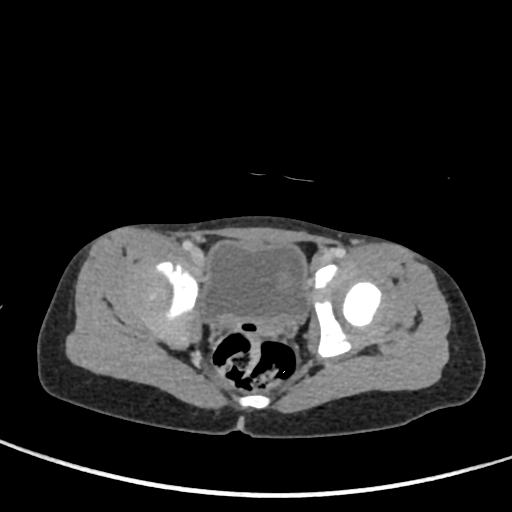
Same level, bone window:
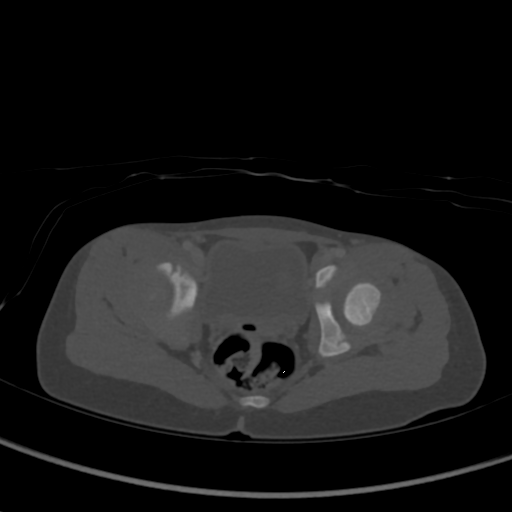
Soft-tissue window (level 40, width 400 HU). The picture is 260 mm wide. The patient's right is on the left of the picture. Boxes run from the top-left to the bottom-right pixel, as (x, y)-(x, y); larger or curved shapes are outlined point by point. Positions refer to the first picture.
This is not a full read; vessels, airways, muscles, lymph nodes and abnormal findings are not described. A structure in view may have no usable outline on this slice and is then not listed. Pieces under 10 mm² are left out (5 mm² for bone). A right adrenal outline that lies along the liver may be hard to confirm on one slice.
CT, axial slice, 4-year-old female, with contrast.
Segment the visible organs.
Head of the right femur at (149, 292)-(156, 300). Bladder at outline (221, 240) (247, 245) (297, 246) (305, 259) (309, 292) (309, 308) (303, 321) (252, 316) (204, 321) (200, 301) (208, 279) (208, 253) with a hole (286, 269) (294, 274) (296, 286) (293, 291) (282, 293) (275, 286) (275, 276). The rectum is at outline (231, 330) (290, 346) (297, 362) (293, 375) (281, 385) (260, 393) (244, 393) (232, 387) (218, 374) (211, 362) (213, 348) (226, 332). Uterus with cervix at outline (236, 317) (248, 317) (256, 319) (279, 319) (282, 321) (283, 327) (280, 331) (273, 335) (255, 335) (240, 329) (230, 329) (229, 321) (230, 319). The large bowel is at (277, 271)-(294, 291). Head of the left femur at outline (358, 282) (368, 282) (380, 291) (380, 300) (375, 311) (372, 314) (372, 318) (368, 323) (364, 325) (355, 325) (350, 323) (345, 318) (343, 313) (343, 304) (346, 294). Remaining bones: outline (164, 262) (169, 262) (172, 266) (173, 271) (176, 270) (177, 266) (179, 266) (181, 268) (181, 272) (187, 273) (195, 281) (197, 287) (197, 294) (192, 307) (173, 317) (169, 317) (168, 314) (170, 312) (174, 298) (174, 286) (169, 278) (157, 267) (158, 265); (241, 396)-(267, 407); (315, 265)-(336, 287); outline (324, 302) (328, 302) (330, 304) (333, 317) (345, 336) (344, 340) (350, 345) (348, 350) (332, 356) (323, 356) (318, 351) (321, 338) (321, 328) (315, 305) (316, 303) (322, 304). Body surface (skin): outline (237, 216) (293, 218) (376, 236) (401, 244) (440, 266) (463, 294) (481, 341) (484, 372) (475, 393) (460, 405) (391, 429) (317, 439) (256, 439) (239, 434) (186, 433) (133, 423) (67, 403) (43, 387) (37, 368) (40, 328) (64, 270) (86, 244) (127, 225) (186, 223).